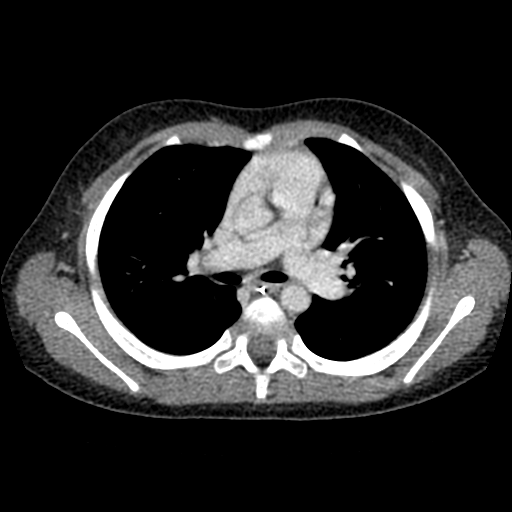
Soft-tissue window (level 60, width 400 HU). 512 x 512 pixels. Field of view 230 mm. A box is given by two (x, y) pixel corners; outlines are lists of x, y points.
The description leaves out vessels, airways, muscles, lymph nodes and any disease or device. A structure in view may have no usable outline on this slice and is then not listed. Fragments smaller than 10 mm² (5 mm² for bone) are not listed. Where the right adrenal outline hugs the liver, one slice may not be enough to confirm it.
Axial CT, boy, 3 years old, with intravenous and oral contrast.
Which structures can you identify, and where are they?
Right lung: outline (181, 146) (227, 147) (247, 155) (231, 183) (216, 225) (212, 230) (205, 229) (201, 233) (187, 252) (181, 270) (170, 278) (180, 283) (195, 279) (230, 287) (239, 305) (237, 317) (214, 342) (189, 353) (167, 351) (140, 338) (112, 305) (100, 266) (100, 239) (106, 218) (127, 180) (160, 150); area 41.5 cm²
Heart: outline (282, 147) (304, 148) (318, 160) (331, 189) (329, 224) (322, 241) (304, 260) (292, 265) (252, 264) (241, 258) (228, 241) (223, 228) (224, 215) (238, 177) (254, 156); area 20.7 cm²
Vertebral canal: (247, 335)-(275, 362)
Esophagus: (252, 281)-(280, 296)
Left lung: outline (323, 141) (354, 150) (398, 190) (419, 228) (425, 260) (421, 294) (415, 304) (405, 304) (398, 313) (400, 322) (396, 333) (379, 347) (345, 359) (327, 357) (312, 350) (297, 327) (298, 319) (315, 300) (338, 306) (369, 303) (383, 314) (392, 315) (382, 296) (394, 292) (386, 292) (377, 284) (385, 284) (391, 289) (395, 284) (392, 279) (371, 275) (361, 269) (365, 260) (359, 255) (360, 246) (369, 240) (384, 239) (372, 233) (377, 219) (357, 235) (353, 226) (345, 234) (336, 228) (338, 192) (315, 150); area 27.2 cm²
Bone: outline (60, 311) (69, 314) (86, 339) (106, 359) (137, 384) (138, 388) (135, 391) (132, 390) (124, 380) (114, 371) (111, 370) (96, 357) (78, 337) (68, 330) (60, 327) (56, 323) (54, 318) (55, 315); outline (126, 173) (127, 175) (111, 201) (103, 218) (99, 231) (96, 252) (93, 260) (92, 272) (88, 264) (86, 255) (86, 235) (90, 221) (106, 192) (121, 176); outline (93, 290) (97, 291) (100, 299) (117, 322) (152, 350) (174, 357) (189, 356) (211, 347) (227, 330) (231, 338) (230, 345) (226, 349) (219, 351) (209, 361) (199, 365) (171, 369) (150, 367) (128, 354) (108, 333) (96, 311) (92, 294); (168, 138)-(178, 143); outline (241, 335) (245, 335) (247, 339) (246, 352) (257, 369) (265, 368) (270, 365) (277, 352) (277, 342) (278, 340) (283, 339) (287, 351) (305, 364) (306, 371) (304, 375) (299, 377) (284, 368) (280, 368) (274, 371) (268, 378) (264, 397) (258, 397) (256, 392) (256, 377) (242, 364) (239, 363) (230, 369) (219, 373) (214, 367) (216, 360) (232, 350) (235, 347) (237, 338); (245, 134)-(271, 148); (245, 298)-(282, 325); outline (429, 297) (428, 314) (415, 341) (397, 360) (374, 373) (345, 376) (317, 371) (292, 350) (293, 338) (298, 335) (303, 344) (312, 353) (327, 360) (347, 362) (369, 356) (387, 347) (403, 334) (417, 319); (339, 134)-(360, 149); outline (403, 184) (410, 186) (422, 198) (428, 207) (433, 224) (433, 242) (429, 241) (426, 238) (418, 217) (404, 191); outline (466, 296) (471, 296) (474, 299) (474, 305) (470, 312) (460, 319) (447, 332) (430, 356) (414, 374) (411, 380) (405, 382) (404, 378) (408, 372) (442, 332) (447, 325) (458, 302)
Body surface (skin): outline (322, 97) (369, 102) (414, 124) (448, 155) (478, 195) (510, 225) (510, 303) (492, 351) (475, 376) (427, 401) (362, 417) (319, 420) (166, 419) (120, 413) (85, 403) (52, 387) (31, 371) (19, 351) (1, 302) (1, 266) (66, 165) (91, 136) (122, 112) (157, 100) (195, 99) (235, 106) (269, 106)